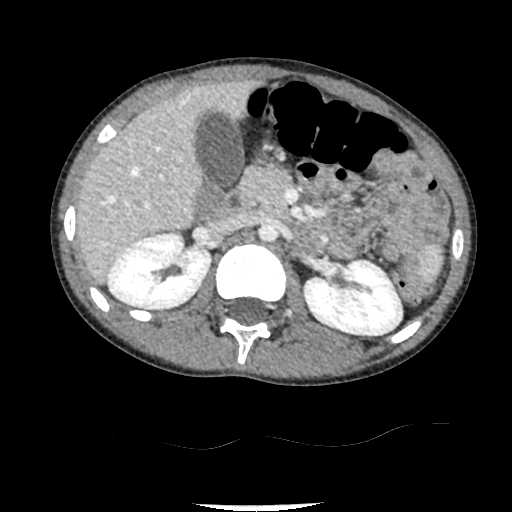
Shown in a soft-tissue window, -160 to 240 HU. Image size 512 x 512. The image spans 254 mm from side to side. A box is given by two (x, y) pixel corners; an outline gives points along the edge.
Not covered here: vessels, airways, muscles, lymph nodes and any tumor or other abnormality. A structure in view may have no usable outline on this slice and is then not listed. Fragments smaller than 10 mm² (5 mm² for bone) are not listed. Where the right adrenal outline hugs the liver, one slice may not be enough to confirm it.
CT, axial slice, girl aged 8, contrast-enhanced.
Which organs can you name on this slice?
Spinal canal, liver, gallbladder, spleen, pancreas, duodenum, small intestine, large intestine, right kidney and left kidney.
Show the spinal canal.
At (229, 296)-(268, 325).
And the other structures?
- Liver: outline (246, 79) (262, 83) (248, 95) (238, 121) (216, 106) (204, 108) (195, 120) (192, 157) (201, 187) (192, 207) (192, 224) (181, 229) (151, 231) (132, 239) (117, 252) (103, 284) (99, 285) (84, 262) (77, 221) (79, 191) (95, 157) (129, 122) (157, 102) (192, 86)
- Gallbladder: outline (210, 108) (220, 110) (233, 121) (243, 147) (241, 169) (235, 180) (224, 186) (210, 184) (200, 172) (195, 159) (194, 138) (198, 119)
- Spleen: (417, 244)-(444, 283)
- Pancreas: (240, 164)-(289, 218)
- Duodenum: outline (235, 186) (238, 187) (239, 199) (246, 207) (247, 211) (239, 214) (217, 215) (218, 209) (226, 194) (230, 189)
- Small intestine: outline (383, 149) (393, 155) (415, 150) (436, 176) (451, 207) (447, 241) (423, 243) (414, 253) (405, 251) (392, 263) (374, 251) (342, 259) (301, 248) (288, 222) (318, 220) (327, 211) (298, 183) (294, 174) (295, 163) (299, 159) (308, 159) (321, 166) (338, 166) (363, 180) (371, 180) (367, 172)
- Large intestine: (194, 184)-(225, 222); outline (287, 78) (305, 79) (336, 98) (395, 121) (406, 134) (408, 147) (397, 154) (386, 147) (379, 150) (363, 173) (292, 155) (278, 144) (269, 122) (264, 118) (251, 117) (246, 109) (248, 98) (254, 91); outline (406, 253) (415, 255) (415, 268) (419, 280) (427, 285) (436, 284) (434, 295) (413, 307) (408, 307) (402, 302) (400, 294) (390, 275) (390, 270) (396, 265) (399, 258)
- Right kidney: outline (164, 233) (178, 233) (183, 237) (185, 247) (200, 246) (210, 253) (211, 263) (194, 294) (185, 302) (166, 309) (143, 309) (114, 297) (108, 290) (107, 277) (119, 254) (144, 237)
- Left kidney: outline (353, 259) (364, 259) (376, 264) (395, 288) (403, 315) (392, 331) (377, 336) (346, 333) (322, 323) (310, 312) (303, 292) (305, 281) (319, 276) (337, 286) (353, 286) (353, 283) (342, 277) (342, 270)
- Bones: (64, 206)-(75, 239); (90, 288)-(109, 311); (98, 125)-(115, 142); (130, 310)-(151, 321); outline (248, 244) (262, 246) (279, 260) (285, 274) (285, 287) (278, 299) (268, 301) (249, 295) (224, 298) (218, 292) (216, 273) (221, 259) (234, 247); outline (226, 319) (232, 319) (240, 325) (244, 326) (252, 326) (262, 322) (266, 325) (267, 330) (270, 333) (267, 337) (262, 337) (259, 335) (252, 341) (243, 363) (240, 363) (238, 361) (239, 342) (235, 336) (228, 331) (222, 332) (220, 330); (391, 321)-(419, 342); (452, 230)-(463, 258)
- Skin surface: outline (237, 57) (296, 60) (355, 78) (380, 91) (428, 126) (461, 168) (473, 199) (477, 227) (475, 261) (469, 283) (453, 315) (439, 333) (421, 350) (394, 367) (368, 377) (325, 385) (282, 385) (245, 377) (174, 373) (150, 365) (106, 340) (83, 319) (64, 291) (52, 253) (50, 215) (58, 178) (81, 133) (116, 97) (150, 76) (211, 60)